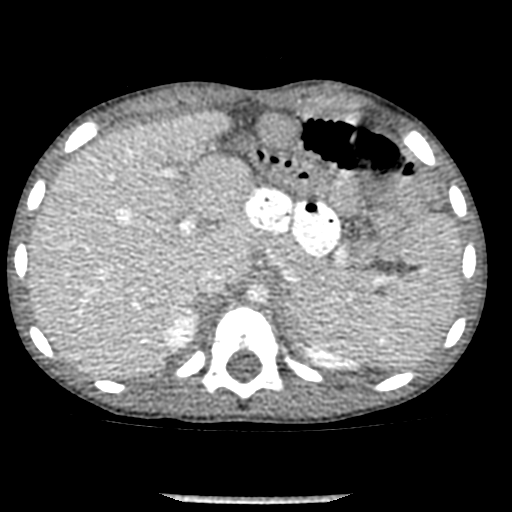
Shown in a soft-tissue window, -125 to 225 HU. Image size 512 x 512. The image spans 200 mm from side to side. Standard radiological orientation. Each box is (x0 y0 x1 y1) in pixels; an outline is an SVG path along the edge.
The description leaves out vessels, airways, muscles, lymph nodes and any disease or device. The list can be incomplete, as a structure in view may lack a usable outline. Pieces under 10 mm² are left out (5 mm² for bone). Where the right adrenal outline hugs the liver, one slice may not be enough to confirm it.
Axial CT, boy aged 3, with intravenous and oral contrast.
Outlined structures:
- Spinal canal: (226 350 261 382)
- Liver: outline M207 109L218 110L233 119V124L218 139L217 146L223 152L241 156L254 175L240 203L248 232L250 263L231 286L202 295L179 309L165 323L159 336L165 359V368L160 373L144 381L133 382L90 376L65 362L55 352L36 323L30 307L28 249L43 200L62 165L93 140L136 124Z; 67.0 cm²
- Spleen: outline M436 211L456 221L461 255L460 296L447 330L424 360L407 369H382L320 345L293 329L285 297L289 284L336 296H361L387 290L418 267L402 259L406 234L414 222Z; 22.2 cm²
- Stomach: outline M237 132L250 134L273 150L298 154L317 163L327 177L328 190L326 194L299 195L270 182L242 153L222 148L225 140Z; 4.9 cm²
- Pancreas: outline M273 236L289 238L304 252L322 262L349 268L374 266L385 271L391 279L382 287L360 292H329L308 287L292 277L279 262L266 240Z; 5.0 cm²
- Small intestine: outline M268 109L338 111L375 124L421 162L445 195L448 211H429L409 225L401 247L400 263L354 265L343 243L342 220L330 203L328 172L312 157L274 148L259 137L256 120L261 112Z; 22.9 cm²
- Large intestine: outline M259 185L275 187L293 200L311 198L327 204L339 218L340 240L347 262L339 264L317 257L306 251L288 233H265L253 228L247 217L244 202L250 191Z; 7.1 cm²
- Right kidney: (161 307 199 356); 1.9 cm²
- Left kidney: outline M299 338L357 362L360 365V367L354 371H348L321 368L310 365L303 361L294 350L293 342Z; 1.8 cm²
- Bones: (14 244 27 277); (27 180 45 209); (30 327 52 356); (65 122 96 152); (95 380 124 392); (176 351 204 377); outline M239 307H247L260 313L270 326L277 345L274 358L281 381L279 389L261 387L247 397H242L224 386L209 391L202 381L211 366L212 347L216 341L218 324L229 311Z with a hole M244 345L259 357L263 366L261 372L251 381L239 383L227 373L225 364L231 354Z; (285 357 321 381); (376 372 412 390); (404 131 434 165); (445 318 464 347); (449 186 466 216); (462 245 475 277)
- Skin surface: outline M308 79L354 84L402 106L436 135L463 175L483 229L487 286L477 327L453 367L433 386L405 403L354 419L315 425L193 424L128 418L80 399L48 376L20 339L2 281L1 264L26 180L56 136L93 106L143 88L183 81L268 87Z